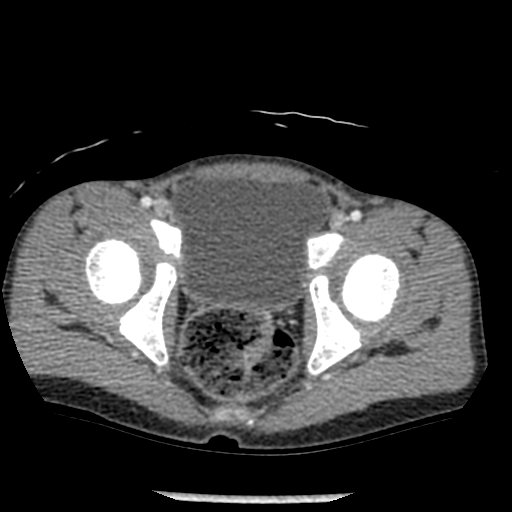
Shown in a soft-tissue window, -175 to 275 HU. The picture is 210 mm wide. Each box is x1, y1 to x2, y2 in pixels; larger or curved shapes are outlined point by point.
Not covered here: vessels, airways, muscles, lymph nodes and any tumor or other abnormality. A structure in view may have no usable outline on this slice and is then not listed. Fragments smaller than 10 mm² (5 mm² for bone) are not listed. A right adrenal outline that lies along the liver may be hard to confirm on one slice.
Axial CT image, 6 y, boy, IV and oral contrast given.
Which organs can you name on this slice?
Urinary bladder, rectum, right femoral head and left femoral head.
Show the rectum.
Outline [214, 306, 256, 310, 287, 328, 299, 347, 295, 376, 265, 396, 243, 401, 218, 401, 195, 387, 178, 360, 178, 338, 191, 314].
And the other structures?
Urinary bladder: outline [216, 176, 302, 182, 317, 186, 328, 194, 329, 212, 305, 241, 305, 283, 300, 297, 293, 303, 271, 308, 221, 304, 194, 299, 182, 288, 179, 277, 181, 233, 172, 215, 172, 194, 184, 181]
Right femoral head: outline [109, 239, 120, 240, 131, 247, 137, 261, 139, 273, 137, 288, 131, 296, 120, 302, 109, 302, 98, 297, 92, 291, 86, 274, 87, 261, 91, 251, 100, 242]
Left femoral head: outline [372, 254, 384, 256, 395, 264, 398, 271, 399, 286, 390, 311, 386, 316, 376, 321, 369, 321, 356, 316, 347, 307, 343, 297, 344, 283, 353, 264, 360, 258]
Other bones: outline [161, 262, 166, 262, 174, 268, 176, 279, 164, 305, 161, 322, 167, 361, 158, 365, 126, 338, 120, 332, 119, 327, 120, 318, 153, 286, 156, 266]; outline [154, 219, 162, 221, 179, 230, 180, 243, 178, 257, 176, 257, 172, 253, 165, 253, 159, 246, 158, 239, 150, 223]; outline [327, 233, 336, 233, 340, 235, 343, 238, 343, 240, 340, 243, 338, 249, 325, 265, 322, 265, 315, 269, 310, 267, 308, 262, 309, 258, 307, 242, 311, 238, 315, 238]; outline [318, 275, 324, 275, 327, 278, 329, 298, 353, 327, 359, 331, 361, 344, 322, 371, 313, 374, 308, 369, 308, 362, 316, 342, 317, 321, 309, 288, 312, 280]
Skin surface: outline [231, 153, 274, 155, 305, 162, 361, 190, 423, 208, 447, 223, 461, 237, 477, 273, 486, 347, 481, 374, 461, 404, 434, 417, 346, 441, 299, 449, 257, 450, 224, 441, 188, 443, 143, 433, 58, 405, 40, 391, 21, 357, 1, 306, 4, 302, 4, 274, 1, 274, 1, 269, 28, 217, 54, 194, 80, 183, 146, 177, 197, 158]